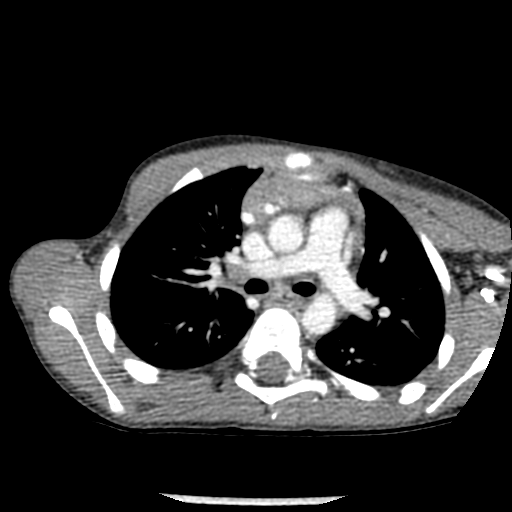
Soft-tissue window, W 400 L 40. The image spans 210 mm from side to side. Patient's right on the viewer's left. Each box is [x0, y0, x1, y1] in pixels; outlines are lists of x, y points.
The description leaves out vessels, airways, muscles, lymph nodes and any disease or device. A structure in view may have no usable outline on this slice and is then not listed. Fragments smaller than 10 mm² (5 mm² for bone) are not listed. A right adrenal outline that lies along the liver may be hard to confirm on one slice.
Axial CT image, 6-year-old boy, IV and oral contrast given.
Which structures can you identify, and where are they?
[{"structure": "spinal canal", "location": ["[256, 353, 288, 382]"]},
{"structure": "right lung", "location": ["outline 238,166 253,170 256,176 241,201 238,243 212,260 207,270 207,284 216,292 229,289 237,293 252,313 251,323 229,351 211,362 179,369 154,365 126,345 112,319 111,284 120,254 140,224 167,197 193,182"]},
{"structure": "left lung", "location": ["outline 371,194 390,205 415,236 437,281 443,307 441,338 435,353 415,374 393,383 369,375 364,369 367,360 358,355 352,345 347,348 344,359 334,365 324,361 317,350 323,338 339,334 353,320 377,328 392,315 393,310 383,297 386,286 380,283 370,288 358,280 366,254 365,201"]},
{"structure": "thymus", "location": ["outline 264,174 288,176 343,188 355,195 363,213 360,216 355,216 346,204 339,200 331,200 317,206 282,205 261,219 245,224 241,218 244,199 254,181"]},
{"structure": "esophagus", "location": ["[270, 284, 303, 305]"]},
{"structure": "bones", "location": ["outline 58,305 65,308 69,312 95,367 106,385 122,406 123,408 121,411 114,411 111,409 106,390 92,370 85,356 84,351 76,338 67,328 56,323 49,316 50,309", "[96, 312, 114, 352]", "[100, 245, 119, 289]", "[124, 359, 157, 383]", "[173, 168, 202, 190]", "outline 240,373 245,374 256,386 262,388 284,388 301,379 307,379 321,381 325,383 326,391 323,394 316,390 302,391 286,396 275,401 272,404 269,404 256,395 240,387 236,383 236,377", "[243, 308, 301, 371]", "[286, 153, 310, 168]", "[287, 374, 294, 379]", "[308, 351, 313, 359]", "[333, 373, 378, 400]", "[399, 382, 425, 404]", "outline 422,234 431,243 445,266 449,277 450,285 448,291 443,287 432,265 422,241", "outline 487,347 491,348 492,351 488,357 486,365 458,385 432,411 426,411 426,409 450,386 465,374 482,350", "[438, 334, 454, 368]"]},
{"structure": "skin surface", "location": ["outline 218,134 268,136 388,160 454,184 510,219 511,282 507,302 510,307 481,376 452,415 420,429 381,435 239,429 140,433 120,429 97,416 68,394 49,374 34,351 12,300 10,277 18,259 40,242 95,232 109,220 131,175 147,158 178,142"]}]